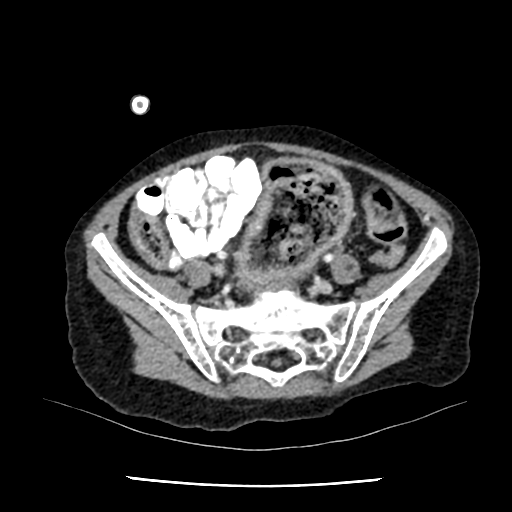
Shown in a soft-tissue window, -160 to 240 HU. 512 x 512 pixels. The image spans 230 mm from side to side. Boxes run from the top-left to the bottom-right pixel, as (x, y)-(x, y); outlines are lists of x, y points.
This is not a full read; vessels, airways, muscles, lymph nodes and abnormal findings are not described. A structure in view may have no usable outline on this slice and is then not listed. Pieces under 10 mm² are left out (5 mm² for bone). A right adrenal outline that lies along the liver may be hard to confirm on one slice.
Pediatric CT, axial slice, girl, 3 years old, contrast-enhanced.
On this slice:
| Label | Position |
|---|---|
| Large bowel | (128, 205)-(169, 271); outline (279, 156) (297, 156) (321, 160) (336, 168) (341, 173) (341, 175) (338, 176) (326, 171) (309, 171) (297, 175) (292, 180) (277, 180) (265, 189) (261, 179) (262, 164) (267, 160); outline (367, 184) (378, 185) (389, 191) (396, 198) (406, 221) (408, 241) (405, 255) (395, 267) (389, 270) (381, 269) (368, 259) (373, 251) (385, 251) (388, 247) (372, 241) (366, 234) (365, 217) (359, 202) (359, 192) |
| Small bowel | outline (216, 155) (251, 158) (259, 173) (261, 193) (238, 233) (223, 247) (207, 259) (190, 257) (179, 271) (170, 272) (168, 232) (157, 217) (133, 203) (136, 190) (184, 166) (199, 167) |
| Rectum | outline (306, 174) (328, 174) (347, 185) (352, 211) (346, 232) (302, 279) (255, 292) (242, 291) (236, 281) (236, 267) (254, 212) (275, 184) (295, 181) |
| Bone | outline (99, 233) (139, 278) (168, 299) (188, 304) (195, 320) (199, 306) (216, 310) (245, 308) (260, 300) (264, 292) (287, 290) (304, 302) (320, 306) (353, 302) (355, 309) (345, 331) (344, 342) (334, 345) (335, 355) (321, 368) (301, 371) (282, 385) (275, 386) (248, 372) (232, 374) (222, 359) (215, 358) (216, 347) (202, 338) (215, 369) (217, 380) (212, 380) (196, 365) (165, 318) (132, 291) (91, 244) with a hole (229, 324) (254, 333) (244, 344) (224, 342) (220, 334) with a hole (315, 326) (326, 333) (326, 342) (311, 346) (298, 336) (289, 335) (291, 331) with a hole (276, 349) (296, 350) (301, 359) (281, 373) (253, 364) (251, 359) (255, 353); outline (435, 227) (444, 234) (446, 248) (389, 303) (358, 363) (348, 376) (341, 381) (337, 381) (335, 379) (336, 370) (349, 343) (353, 323) (361, 303) (379, 296) (414, 264) |
| Body surface (skin) | outline (268, 125) (309, 126) (339, 136) (432, 188) (461, 212) (475, 237) (480, 264) (469, 358) (464, 370) (457, 378) (442, 385) (410, 384) (376, 391) (321, 417) (257, 422) (227, 431) (179, 428) (111, 409) (82, 380) (70, 350) (65, 309) (65, 252) (74, 227) (120, 178) (163, 146) (200, 132) |